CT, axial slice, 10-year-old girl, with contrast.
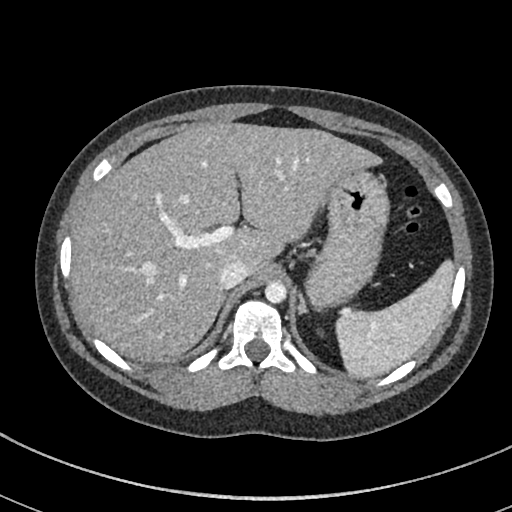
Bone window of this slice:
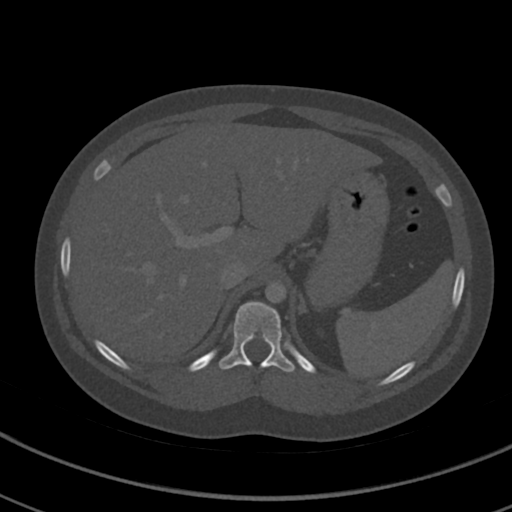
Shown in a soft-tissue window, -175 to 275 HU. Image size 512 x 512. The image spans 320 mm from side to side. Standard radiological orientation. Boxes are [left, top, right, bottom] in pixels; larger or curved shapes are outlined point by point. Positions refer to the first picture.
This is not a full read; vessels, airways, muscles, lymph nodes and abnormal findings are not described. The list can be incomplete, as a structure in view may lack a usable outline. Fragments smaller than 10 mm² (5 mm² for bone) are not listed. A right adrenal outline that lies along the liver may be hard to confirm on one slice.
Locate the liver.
Outline 228,123 324,131 376,154 383,162 341,173 332,182 301,239 285,245 257,271 227,288 221,294 210,327 190,348 176,357 158,362 126,357 94,332 75,300 71,256 80,218 102,182 138,153 184,130.
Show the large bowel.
At [402, 183, 419, 198]; [404, 204, 422, 234].
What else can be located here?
Vertebral canal: [244, 338, 269, 361]
Spleen: outline 446,258 454,264 451,290 443,314 426,342 407,360 384,373 371,377 349,374 340,355 336,319 349,311 387,308 421,285
Stomach: outline 356,170 367,170 377,177 389,197 390,213 379,263 367,283 349,300 335,309 319,312 310,304 304,278 328,233 330,192 342,175
Left adrenal: [297, 292, 309, 315]
Left kidney: [315, 326, 326, 339]
Bone: [60, 238, 71, 276]; [94, 160, 111, 180]; outline 95,340 103,342 110,349 113,350 127,364 129,369 124,369 116,365 102,355 96,347 94,342; outline 212,350 216,351 215,354 205,367 195,371 190,371 188,369 189,366 196,359; outline 250,301 261,302 277,312 281,330 280,349 284,356 294,365 292,371 287,372 271,365 260,367 260,364 271,350 269,344 262,337 260,325 257,326 253,333 254,337 246,342 243,347 246,356 251,362 250,366 238,364 222,369 218,365 219,361 231,351 234,344 233,326 236,313 241,305; outline 287,340 300,354 312,364 315,368 315,371 313,373 307,372 303,369 290,351 284,347 284,343; outline 411,361 415,363 413,367 405,375 389,383 382,385 378,384 400,366; [435, 184, 451, 206]; [451, 268, 464, 307]
Body surface (skin): outline 233,84 330,90 383,104 425,129 454,160 471,185 483,210 491,241 493,292 489,317 477,350 463,372 435,402 416,415 373,433 331,441 263,434 216,438 181,435 138,423 112,411 88,394 54,353 38,310 34,268 42,219 61,176 92,139 138,106 174,92